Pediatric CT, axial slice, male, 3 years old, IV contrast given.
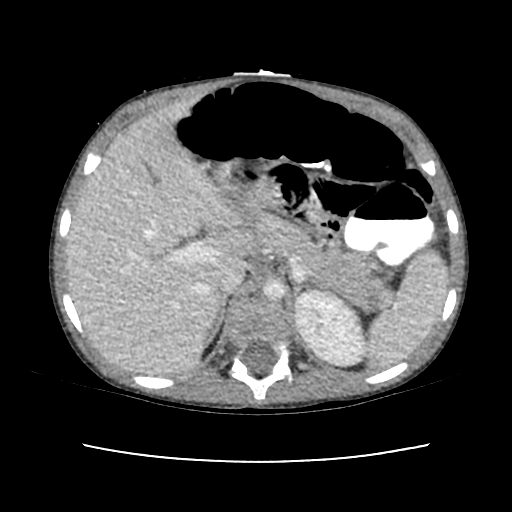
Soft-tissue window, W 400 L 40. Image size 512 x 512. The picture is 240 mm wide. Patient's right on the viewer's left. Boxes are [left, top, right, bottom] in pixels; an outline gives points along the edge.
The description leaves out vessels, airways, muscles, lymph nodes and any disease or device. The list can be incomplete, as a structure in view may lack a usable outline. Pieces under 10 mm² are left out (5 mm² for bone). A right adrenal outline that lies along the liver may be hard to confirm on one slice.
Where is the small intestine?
Outline 282,161 343,182 377,187 348,213 340,238 349,251 364,253 393,270 395,277 391,281 356,277 340,271 301,226 258,205 256,196 264,184 267,165; outline 410,167 419,169 431,185 435,194 434,201 431,207 415,190 400,180 400,177 403,174 403,172.
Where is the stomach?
Outline 238,160 259,162 264,166 261,185 258,191 251,196 240,195 227,191 218,183 216,179 216,174 222,166.
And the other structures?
- Liver: outline 188,97 193,100 173,123 173,136 223,198 235,225 251,245 250,263 242,282 235,289 221,293 219,310 201,344 201,355 196,365 176,375 146,376 115,367 90,341 70,293 66,244 78,201 111,141 144,116
- Large intestine: outline 260,78 302,86 373,116 393,129 405,144 408,160 398,179 418,194 434,215 434,241 420,247 400,265 390,267 365,251 350,249 342,235 350,214 377,191 377,183 339,179 289,160 236,158 209,171 179,143 174,125 198,97 220,86
- Right adrenal gland: outline 224,294 227,295 228,299 221,325 210,344 203,349 220,315 223,305
- Spinal canal: outline 257,339 264,339 271,342 277,352 277,360 274,366 265,372 255,372 250,370 243,363 241,357 242,348 247,343
- Pancreas: outline 262,215 278,216 295,224 318,246 339,273 359,280 380,280 390,286 394,291 392,302 380,311 367,314 336,291 312,283 295,258 279,252 258,236 254,225
- Left adrenal gland: [291, 280, 309, 295]
- Left kidney: outline 310,289 333,292 354,310 360,320 366,342 365,355 361,361 346,367 331,365 316,356 306,345 295,324 294,302 297,296
- Spleen: outline 427,247 437,250 447,266 447,290 440,313 427,336 406,357 391,365 371,364 367,349 370,326 378,315 393,304 409,264
- Bones: [59, 210, 70, 236]; [63, 295, 81, 331]; [84, 153, 100, 174]; [135, 376, 172, 388]; outline 281,346 284,346 284,349 287,352 287,366 290,372 289,375 287,374 281,379 276,380 267,387 263,398 257,399 254,396 253,390 245,382 235,378 232,375 232,367 234,361 237,358 245,366 247,370 246,373 255,380 260,381 273,373 273,367 277,363 282,352 280,348; [366, 363, 406, 383]; [421, 161, 435, 175]; [443, 290, 456, 319]; [447, 210, 458, 233]
- Skin surface: outline 232,78 269,78 335,86 369,94 404,112 435,148 463,214 468,247 467,282 459,315 447,341 433,361 408,382 369,397 300,408 198,407 119,389 97,376 70,344 54,307 48,259 58,200 81,150 99,125 134,96 174,84